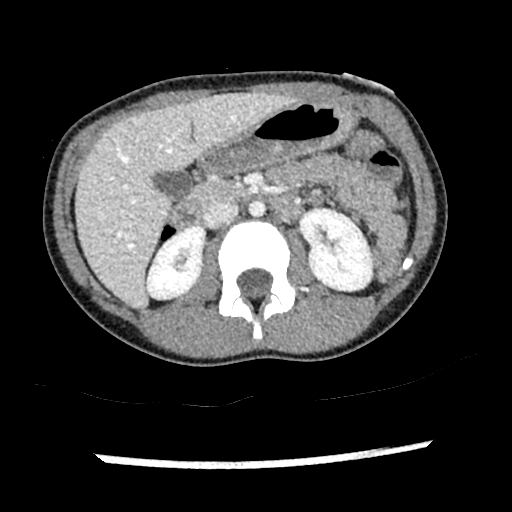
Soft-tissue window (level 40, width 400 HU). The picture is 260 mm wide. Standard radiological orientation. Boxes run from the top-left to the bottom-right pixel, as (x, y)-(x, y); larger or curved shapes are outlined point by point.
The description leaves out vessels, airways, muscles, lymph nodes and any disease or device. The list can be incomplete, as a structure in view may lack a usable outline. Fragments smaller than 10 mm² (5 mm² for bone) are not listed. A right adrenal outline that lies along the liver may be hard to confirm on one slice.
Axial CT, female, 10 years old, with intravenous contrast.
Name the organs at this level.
Liver, right kidney, gallbladder, large intestine, duodenum, pancreas, stomach, spinal canal, small intestine and left kidney.
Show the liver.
Outline (230, 93) (263, 93) (297, 99) (204, 151) (184, 168) (163, 169) (152, 176) (153, 190) (169, 199) (171, 205) (144, 271) (147, 305) (133, 308) (97, 278) (83, 252) (75, 213) (76, 187) (82, 166) (102, 136) (123, 118).
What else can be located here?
- Right kidney: outline (191, 226) (199, 226) (205, 233) (201, 253) (201, 270) (195, 283) (187, 292) (176, 297) (162, 300) (153, 298) (147, 290) (147, 277) (158, 251) (170, 238)
- Gallbladder: (154, 170)-(191, 197)
- Large intestine: (159, 221)-(176, 243); outline (361, 129) (373, 130) (378, 133) (386, 148) (400, 160) (402, 179) (399, 183) (386, 181) (378, 176) (363, 160) (349, 156) (345, 153) (344, 148) (346, 143); (373, 247)-(402, 283); (396, 198)-(409, 222)
- Duodenum: (167, 197)-(204, 229); (191, 170)-(203, 182); outline (289, 192) (295, 193) (295, 195) (292, 198) (292, 201) (296, 206) (302, 209) (299, 217) (292, 223) (288, 223) (280, 218) (272, 210) (270, 206) (263, 201) (244, 201) (244, 198) (248, 194) (270, 195)
- Pancreas: outline (213, 180) (230, 180) (239, 183) (244, 189) (244, 196) (240, 200) (236, 201) (223, 198) (217, 199) (204, 210) (202, 208) (201, 202) (198, 199) (189, 198) (188, 196) (197, 185) (203, 182)
- Stomach: outline (301, 100) (330, 100) (345, 104) (355, 111) (359, 124) (349, 138) (332, 147) (231, 175) (202, 174) (197, 163) (200, 156)
- Spinal canal: (242, 271)-(269, 296)
- Small intestine: outline (326, 153) (339, 153) (359, 161) (379, 179) (393, 186) (397, 200) (393, 212) (402, 216) (407, 226) (402, 247) (379, 245) (376, 233) (368, 223) (338, 203) (337, 185) (308, 179) (291, 185) (275, 185) (264, 178) (263, 173) (267, 168)
- Left kidney: outline (315, 208) (328, 208) (345, 215) (363, 234) (372, 257) (371, 279) (364, 288) (357, 291) (333, 289) (321, 283) (312, 273) (308, 259) (310, 244) (302, 235) (299, 222) (306, 211)
- Bones: outline (252, 221) (272, 225) (284, 239) (289, 251) (286, 278) (294, 290) (291, 307) (265, 319) (265, 307) (271, 302) (273, 276) (260, 267) (248, 268) (237, 276) (239, 297) (249, 308) (252, 320) (258, 323) (260, 338) (253, 336) (252, 320) (248, 321) (241, 316) (225, 316) (219, 311) (223, 285) (218, 262) (219, 250) (231, 228); (403, 258)-(411, 269)
- Skin surface: outline (275, 70) (344, 73) (367, 78) (392, 91) (413, 115) (438, 164) (447, 201) (443, 246) (429, 280) (410, 308) (384, 333) (353, 351) (329, 359) (254, 359) (198, 366) (167, 361) (130, 346) (84, 312) (63, 285) (48, 254) (43, 230) (43, 199) (48, 169) (58, 143) (67, 130) (87, 113) (148, 84) (196, 74)